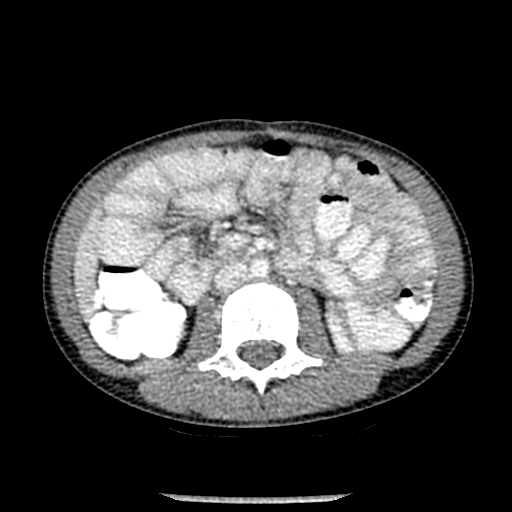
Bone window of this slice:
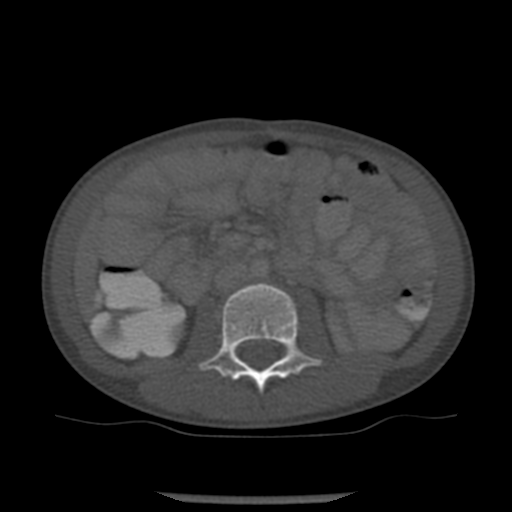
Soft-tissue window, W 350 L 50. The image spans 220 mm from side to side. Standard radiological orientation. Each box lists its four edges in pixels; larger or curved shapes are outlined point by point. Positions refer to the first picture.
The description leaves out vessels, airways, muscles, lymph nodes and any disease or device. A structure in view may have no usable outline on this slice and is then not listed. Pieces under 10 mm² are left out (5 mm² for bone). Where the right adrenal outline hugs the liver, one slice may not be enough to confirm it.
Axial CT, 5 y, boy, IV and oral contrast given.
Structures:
[{"structure": "liver", "location": ["left=74, top=206, right=98, bottom=323"]},
{"structure": "large bowel", "location": ["outline (105, 263) (139, 267) (184, 307) (187, 316) (177, 322) (170, 332) (170, 340) (175, 347) (172, 354) (160, 358) (141, 354) (135, 359) (123, 360) (110, 355) (95, 342) (89, 324) (99, 305) (97, 276)", "left=262, top=138, right=289, bottom=155", "left=392, top=282, right=433, bottom=326"]},
{"structure": "small bowel", "location": ["outline (202, 147) (253, 148) (269, 158) (286, 158) (297, 147) (309, 147) (325, 152) (334, 160) (341, 154) (348, 154) (352, 159) (375, 160) (396, 187) (410, 194) (420, 206) (435, 251) (436, 274) (431, 281) (403, 279) (391, 293) (390, 308) (413, 330) (407, 342) (392, 351) (339, 352) (326, 322) (325, 294) (314, 287) (293, 283) (276, 270) (274, 259) (280, 228) (268, 215) (251, 207) (213, 221) (198, 221) (177, 208) (166, 213) (161, 225) (162, 234) (166, 237) (190, 234) (199, 256) (208, 254) (224, 232) (239, 231) (250, 237) (245, 249) (215, 272) (204, 295) (193, 304) (185, 303) (166, 289) (140, 264) (104, 261) (99, 249) (99, 228) (102, 201) (107, 191) (128, 171) (152, 158)"]},
{"structure": "right kidney", "location": ["left=172, top=324, right=183, bottom=343"]},
{"structure": "bone", "location": ["outline (260, 284) (274, 285) (290, 296) (298, 318) (295, 346) (305, 355) (321, 360) (319, 365) (307, 366) (284, 378) (268, 378) (261, 392) (248, 376) (234, 380) (229, 375) (222, 376) (213, 368) (201, 370) (198, 366) (212, 357) (221, 346) (221, 307) (228, 297) (241, 287) with a hole (262, 338) (282, 343) (287, 352) (259, 371) (242, 361) (235, 349) (243, 341)"]},
{"structure": "body surface (skin)", "location": ["outline (224, 118) (303, 120) (350, 130) (405, 153) (438, 183) (451, 202) (468, 241) (473, 267) (473, 296) (469, 317) (457, 345) (429, 378) (392, 400) (348, 415) (280, 428) (226, 429) (180, 423) (131, 407) (89, 382) (64, 356) (46, 318) (42, 272) (50, 229) (69, 192) (98, 162) (131, 143) (188, 124)"]}]